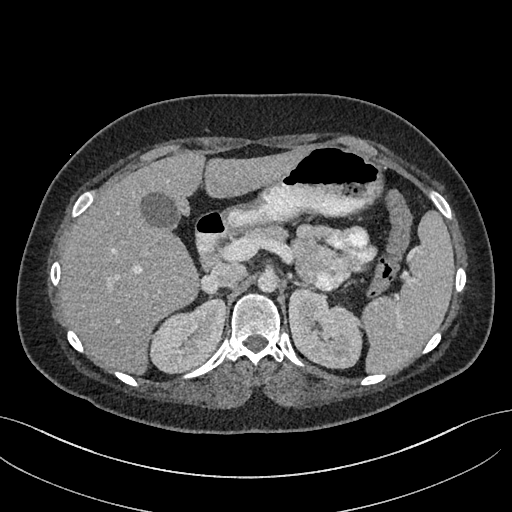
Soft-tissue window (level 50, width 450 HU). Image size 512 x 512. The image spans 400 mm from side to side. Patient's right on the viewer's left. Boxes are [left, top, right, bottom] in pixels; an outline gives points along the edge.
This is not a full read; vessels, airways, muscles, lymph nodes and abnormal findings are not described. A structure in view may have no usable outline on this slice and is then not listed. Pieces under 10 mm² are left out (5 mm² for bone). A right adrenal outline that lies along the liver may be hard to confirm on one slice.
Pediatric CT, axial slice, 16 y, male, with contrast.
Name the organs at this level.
Liver, gallbladder, right kidney, duodenum, stomach, pancreas, vertebral canal, left kidney, small bowel, spleen and large bowel.
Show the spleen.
Outline 431,210 441,216 453,254 452,289 447,308 440,324 410,361 387,373 370,373 366,370 369,340 362,324 362,312 376,298 397,299 400,296 402,285 410,279 409,263 420,243 420,220.
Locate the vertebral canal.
Outline 255,335 260,336 264,341 264,346 258,351 250,349 247,345 247,340 251,336.
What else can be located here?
Liver: outline 306,146 310,148 290,167 258,189 230,197 213,197 206,193 202,183 185,198 190,208 186,216 174,198 161,189 154,188 141,194 136,206 138,218 150,228 172,233 181,242 198,275 197,294 188,304 169,313 154,326 148,339 147,369 144,373 116,368 88,349 64,306 61,264 72,229 97,199 133,172 170,156 197,153 206,161 211,158 247,159
Gallbladder: outline 153,190 163,192 169,196 177,205 180,211 180,218 174,228 165,229 147,225 139,216 138,204 140,198 144,194
Right kidney: outline 213,299 222,300 225,308 221,335 213,351 201,363 182,372 168,373 158,368 151,358 151,344 158,329 170,317 190,313 202,303
Duodenum: outline 214,210 219,212 228,232 229,238 221,250 221,258 219,261 207,272 205,272 200,262 194,228 196,220 200,216
Stomach: outline 323,145 349,149 377,165 383,186 373,204 346,216 325,217 305,213 285,222 248,227 237,236 230,233 222,215 224,210 253,202 304,154
Pancreas: outline 269,225 275,225 282,228 287,232 287,237 282,241 270,238 263,238 256,241 252,241 244,238 244,233 246,231
Left kidney: outline 298,288 321,294 329,308 337,306 353,319 361,334 360,352 353,365 339,368 321,365 306,357 298,349 292,336 289,315 289,301
Small bowel: outline 304,223 323,224 339,230 355,225 366,228 371,243 377,248 370,268 362,273 351,272 346,280 330,291 304,282 296,273 295,254 290,245 290,241 296,236 296,228
Large bowel: outline 391,188 399,190 411,212 411,233 399,270 392,284 381,294 375,297 367,297 366,292 372,279 376,262 386,249 390,233 391,224 384,196
Bone: outline 56,262 60,268 60,277 58,282 54,284 50,276 50,271 53,264; outline 69,331 72,331 77,336 82,346 81,351 76,349 69,342; outline 87,192 92,196 90,204 79,214 75,216 73,215 72,212 76,202 83,194; [115, 372, 136, 385]; outline 250,294 262,296 275,306 279,317 278,336 280,337 284,333 287,335 293,352 302,365 294,363 285,354 279,361 268,353 256,363 243,354 233,360 226,356 210,370 192,377 185,377 202,366 225,340 230,340 234,308 242,298 with a hole 252,332 259,333 268,340 268,344 256,354 242,344 242,341; outline 380,374 384,375 384,377 380,381 368,384 363,384 361,382 364,378 370,375; outline 436,333 440,335 439,341 432,349 424,352 427,343; outline 433,192 437,193 445,200 450,210 450,217 447,217 440,211 431,197 431,194; outline 460,268 463,270 465,274 465,283 460,290 457,290 455,280 456,274
Body surface (skin): outline 203,94 332,94 355,98 400,116 437,147 463,179 475,201 493,260 495,295 491,326 479,354 466,369 380,413 338,427 288,433 220,435 166,431 117,417 61,389 37,368 26,354 20,338 16,290 26,243 52,181 62,167 111,122 149,104